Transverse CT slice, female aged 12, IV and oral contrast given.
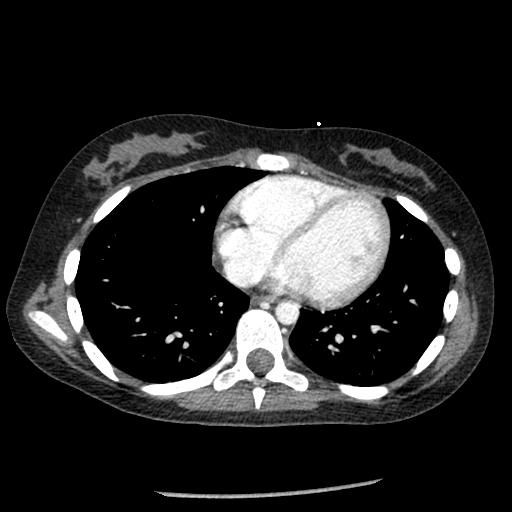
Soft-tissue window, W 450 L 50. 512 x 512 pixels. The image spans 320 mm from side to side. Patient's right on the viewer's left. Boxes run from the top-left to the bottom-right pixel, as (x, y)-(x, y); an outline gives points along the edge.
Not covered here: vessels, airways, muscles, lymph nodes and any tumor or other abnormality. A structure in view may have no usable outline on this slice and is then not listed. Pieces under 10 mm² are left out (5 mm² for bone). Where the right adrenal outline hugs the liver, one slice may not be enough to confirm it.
Structures:
Spinal canal: (246, 347)-(276, 375). Right lung: outline (224, 166) (262, 172) (260, 177) (239, 188) (225, 202) (215, 219) (209, 244) (211, 266) (247, 297) (247, 307) (237, 316) (233, 334) (224, 349) (198, 373) (177, 377) (172, 374) (164, 381) (133, 375) (104, 354) (86, 324) (76, 293) (82, 248) (92, 231) (125, 198) (141, 187) (164, 178) with a hole (112, 301) (132, 308) (117, 310) (110, 303) with a hole (174, 329) (180, 330) (183, 338) (190, 342) (180, 362) (177, 361) (177, 348) (181, 341) (163, 343) (164, 337). Left lung: outline (387, 200) (396, 202) (422, 222) (441, 246) (447, 271) (447, 290) (439, 324) (421, 354) (392, 379) (361, 383) (350, 376) (319, 373) (295, 352) (290, 336) (305, 310) (335, 317) (342, 312) (346, 316) (346, 310) (352, 310) (352, 304) (380, 276) (388, 259) (392, 238) with a hole (326, 323) (334, 326) (325, 334) (319, 333) (318, 330) with a hole (370, 323) (379, 323) (391, 332) (372, 334) (367, 327) with a hole (337, 331) (345, 339) (339, 346) (340, 352) (332, 356) (326, 345). Heart at outline (279, 173) (300, 174) (365, 192) (383, 206) (390, 225) (387, 253) (374, 278) (349, 302) (323, 309) (278, 291) (242, 287) (224, 276) (215, 239) (222, 211) (247, 185). Esophagus: (262, 293)-(280, 304). The right breast is at outline (160, 128) (180, 129) (195, 133) (205, 141) (205, 145) (197, 151) (184, 155) (145, 157) (130, 171) (104, 183) (96, 183) (83, 175) (82, 169) (85, 163) (109, 142) (135, 130). Left breast at outline (346, 141) (372, 147) (378, 147) (384, 144) (388, 145) (400, 159) (420, 166) (431, 178) (435, 185) (435, 190) (426, 193) (391, 175) (355, 161) (343, 162) (335, 159) (332, 155) (334, 147). Skeleton at outline (35, 312) (43, 312) (47, 314) (65, 334) (66, 339) (60, 339) (39, 325) (30, 316) (30, 313); (63, 250)-(79, 284); (66, 297)-(82, 332); outline (84, 341) (92, 343) (100, 351) (111, 366) (112, 371) (117, 380) (108, 377) (94, 364) (84, 349); outline (127, 186) (129, 187) (129, 190) (125, 196) (107, 214) (99, 220) (94, 221) (94, 216) (102, 204) (116, 192); outline (250, 310) (263, 310) (275, 320) (282, 338) (281, 357) (284, 365) (289, 371) (300, 374) (307, 380) (307, 387) (303, 391) (266, 377) (274, 366) (275, 358) (262, 347) (251, 350) (246, 356) (246, 365) (253, 378) (239, 379) (225, 389) (215, 389) (212, 380) (196, 389) (165, 396) (154, 395) (142, 389) (153, 384) (178, 382) (198, 376) (218, 364) (228, 352) (231, 360) (224, 363) (215, 376) (232, 368) (238, 357) (237, 328) (240, 319); (253, 387)-(264, 408); (257, 154)-(289, 170); (340, 385)-(387, 400); outline (397, 196) (406, 197) (417, 205) (425, 214) (427, 220) (424, 221) (412, 214) (398, 201); outline (438, 336) (443, 336) (444, 338) (444, 342) (441, 349) (422, 370) (415, 374) (413, 372) (417, 366) (418, 361) (432, 341); (444, 290)-(458, 321); (445, 248)-(460, 274). Outer skin contour: outline (160, 114) (198, 114) (268, 128) (363, 128) (399, 138) (433, 159) (470, 202) (491, 257) (494, 285) (491, 332) (485, 351) (469, 376) (435, 407) (400, 421) (371, 425) (233, 427) (159, 421) (127, 413) (55, 379) (36, 366) (14, 338) (7, 299) (38, 212) (59, 174) (89, 142) (125, 122).